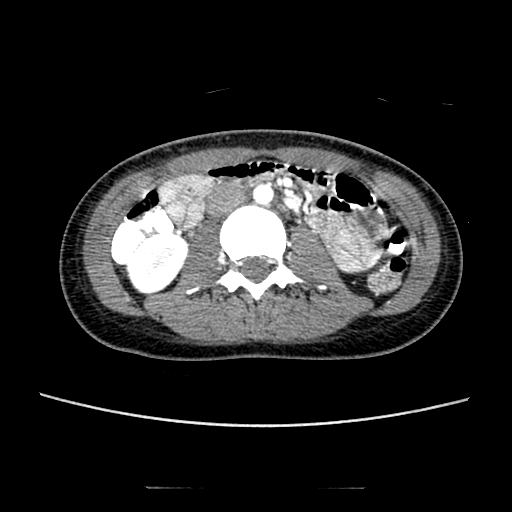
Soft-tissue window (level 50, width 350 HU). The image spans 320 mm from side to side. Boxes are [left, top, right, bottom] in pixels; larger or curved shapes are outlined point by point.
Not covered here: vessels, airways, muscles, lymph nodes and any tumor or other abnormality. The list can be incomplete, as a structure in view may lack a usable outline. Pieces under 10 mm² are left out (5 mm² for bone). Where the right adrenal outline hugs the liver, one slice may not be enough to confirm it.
Transverse CT slice, girl aged 15, with intravenous and oral contrast.
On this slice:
| Organ or tissue | Where |
|---|---|
| Small intestine | outline 258,159 331,170 360,179 373,194 388,225 387,236 373,264 358,271 344,271 337,267 319,232 306,225 305,215 311,208 311,193 288,175 254,185 244,181 221,181 213,189 205,216 198,224 184,230 174,222 160,195 159,186 164,180; 40.0 cm² |
| Large intestine | outline 154,188 157,189 159,201 175,229 155,231 148,234 131,250 125,263 120,264 114,260 111,252 111,244 118,223 124,212 133,202; [366, 221, 408, 295]; 16.9 cm² |
| Right kidney | outline 160,233 173,233 181,237 187,245 187,252 179,270 166,286 155,291 142,292 135,288 130,279 127,261 143,241; 10.3 cm² |
| Bones | outline 248,206 261,208 278,219 285,232 286,240 281,262 298,279 283,287 273,283 258,298 252,296 243,286 230,291 220,282 226,273 235,271 248,280 259,283 278,266 276,259 264,255 250,255 234,261 223,250 220,243 222,225 235,210 |
| Skin surface | outline 250,128 303,130 356,142 410,168 439,195 457,226 463,265 452,303 428,332 401,349 361,359 242,357 170,361 108,347 82,328 71,313 62,291 59,255 68,220 85,193 115,165 153,146 197,134 |